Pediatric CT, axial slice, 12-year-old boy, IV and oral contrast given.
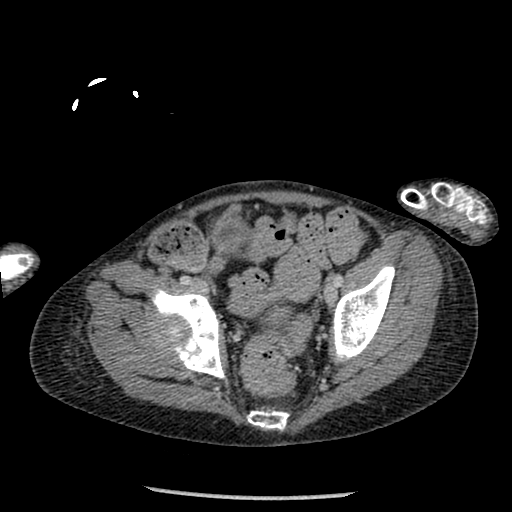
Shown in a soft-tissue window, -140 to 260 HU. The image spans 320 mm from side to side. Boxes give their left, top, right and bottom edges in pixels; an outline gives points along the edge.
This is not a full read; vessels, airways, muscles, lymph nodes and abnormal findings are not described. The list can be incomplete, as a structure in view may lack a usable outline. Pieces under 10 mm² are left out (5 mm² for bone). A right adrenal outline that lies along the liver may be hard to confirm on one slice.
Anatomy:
[{"structure": "large intestine", "location": ["outline (179, 220) (186, 220) (201, 230) (207, 246) (206, 258) (208, 260) (216, 255) (225, 260) (225, 266) (217, 274) (211, 276) (200, 271) (183, 271) (154, 263) (149, 259) (147, 250) (156, 234) (167, 225)", "outline (345, 205) (351, 208) (360, 229) (368, 235) (354, 260) (334, 264) (320, 273) (319, 284) (310, 298) (302, 303) (286, 299) (277, 301) (252, 319) (230, 313) (224, 307) (222, 301) (229, 293) (226, 279) (251, 265) (244, 252) (254, 222) (261, 215) (267, 214) (277, 221) (286, 211) (294, 211) (299, 218) (312, 211) (325, 216) (330, 210)", "outline (316, 299) (319, 303) (319, 318) (309, 335) (305, 348) (300, 353) (296, 353) (292, 341) (284, 333) (284, 331) (287, 324) (296, 314) (301, 311) (309, 312)"], "area": "52.1 cm²"},
{"structure": "urinary bladder", "location": ["outline (232, 203) (241, 204) (241, 217) (250, 227) (239, 257) (228, 257) (220, 253) (210, 241) (207, 231) (209, 222)", "outline (279, 303) (290, 303) (294, 306) (295, 311) (284, 323) (281, 331) (277, 333) (264, 328) (260, 323) (260, 319) (269, 308)"], "area": "9.2 cm²"},
{"structure": "rectum", "location": ["outline (256, 335) (278, 336) (288, 340) (291, 344) (292, 359) (289, 365) (296, 374) (296, 381) (294, 386) (283, 395) (276, 397) (255, 395) (244, 385) (240, 370) (240, 359) (248, 340)"], "area": "11.4 cm²"},
{"structure": "right femoral head", "location": ["left=168, top=322, right=183, bottom=336"]},
{"structure": "other bones", "location": ["outline (12, 254) (28, 254) (28, 257) (31, 259) (30, 264) (23, 271) (12, 277) (5, 279) (2, 276) (3, 273) (1, 271) (1, 257) (4, 255) (6, 256)", "outline (159, 290) (170, 295) (198, 294) (207, 300) (218, 323) (218, 351) (223, 377) (193, 370) (185, 365) (179, 356) (179, 352) (175, 349) (179, 347) (183, 351) (186, 348) (185, 346) (192, 336) (192, 328) (181, 315) (160, 312) (154, 302)", "outline (253, 411) (268, 414) (272, 412) (282, 412) (288, 415) (285, 419) (285, 424) (282, 428) (266, 427) (256, 425) (248, 420) (250, 413)", "outline (386, 266) (393, 268) (394, 275) (386, 307) (375, 333) (359, 353) (350, 357) (339, 356) (334, 342) (334, 315) (338, 302) (347, 293) (366, 286)", "outline (408, 189) (414, 189) (423, 196) (425, 201) (424, 207) (413, 207) (402, 200) (401, 196) (403, 192)", "outline (439, 183) (447, 184) (453, 190) (460, 188) (463, 193) (466, 196) (469, 196) (472, 200) (482, 202) (485, 205) (487, 211) (487, 219) (481, 223) (478, 218) (470, 220) (465, 209) (458, 210) (453, 207) (443, 206) (432, 194) (432, 187) (435, 184)"]},
{"structure": "skin surface", "location": ["outline (8, 242) (18, 242) (25, 244) (35, 252) (38, 259) (37, 268) (34, 273) (23, 284) (15, 289) (1, 288) (0, 246) (2, 243)", "outline (437, 177) (463, 182) (486, 196) (495, 209) (497, 229) (487, 241) (463, 250) (475, 288) (478, 315) (475, 347) (467, 369) (448, 393) (413, 415) (343, 439) (284, 447) (239, 448) (161, 437) (120, 425) (59, 401) (37, 382) (30, 364) (30, 339) (48, 299) (92, 261) (174, 204) (224, 184) (287, 180) (392, 208) (404, 185)"]}]